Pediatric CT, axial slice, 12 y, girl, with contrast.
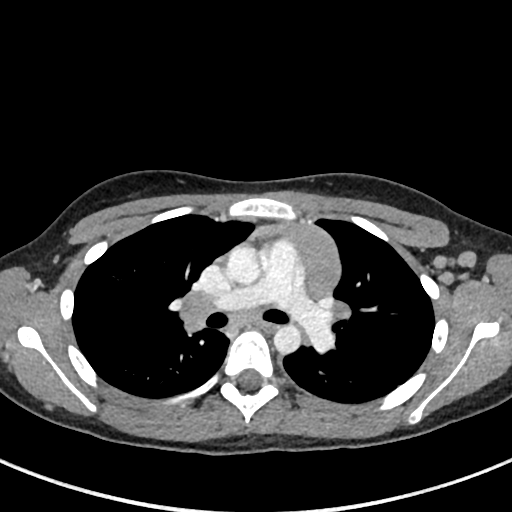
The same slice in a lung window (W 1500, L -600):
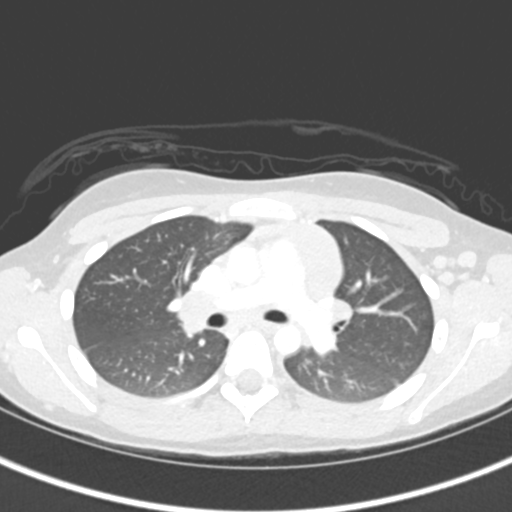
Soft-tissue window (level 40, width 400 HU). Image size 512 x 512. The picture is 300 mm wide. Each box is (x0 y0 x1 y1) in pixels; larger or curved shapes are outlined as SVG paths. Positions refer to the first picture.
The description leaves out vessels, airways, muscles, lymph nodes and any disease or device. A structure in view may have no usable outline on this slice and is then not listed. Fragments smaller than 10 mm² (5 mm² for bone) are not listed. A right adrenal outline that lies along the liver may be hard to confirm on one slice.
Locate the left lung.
Outline M320 220L348 222L388 244L417 277L431 303L433 332L425 357L403 382L373 399L344 402L322 397L299 385L284 367L285 358L300 348H312L321 356L334 350L336 332L333 326L352 314L351 307L334 295L342 277V261L336 241L319 225Z.
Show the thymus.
Outline M271 223L314 224L322 228L333 239L339 256L340 275L329 292L320 297L311 295L308 286V271L302 254L286 236L278 233L248 239L258 227Z.
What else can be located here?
- Right lung: outline M187 215L205 216L221 223L242 222L247 226L246 237L216 257L199 273L189 289L167 307L177 314L188 336L204 329L212 314H222L226 321L218 329L228 340L227 349L219 367L200 385L161 397L136 395L103 379L80 349L72 323L74 293L85 270L114 244L152 224Z
- Vertebral canal: (235 370 262 393)
- Esophagus: (251 320 275 335)
- Bone: outline M24 326L31 327L37 332L42 345L51 360L71 384L95 406L94 411L89 409L64 383L53 366L41 352L35 348L27 347L21 344L18 339L17 332L21 327Z; (60 290 73 319); outline M69 346H73L89 364L95 375V385H91L83 380L76 371L69 357Z; outline M102 242H105L107 245L104 252L93 261L86 263L84 261V258L87 252L96 244Z; (152 208 190 221); outline M214 377H216L215 382L204 392L194 396L183 397L174 401L181 396L193 392Z; outline M225 383H230L233 385L242 396H253L257 394L265 385L273 386L278 392L260 406L250 416L247 422L245 420V416L239 408L227 399L221 392V388Z; (225 331 272 377); (230 198 294 218); outline M353 217L363 218L372 223L385 234L387 239H384L360 226L352 220Z; outline M418 374H424L425 376L421 385L412 395L396 406L388 409H381L385 398L389 394Z; outline M481 322H497L499 325L498 332L494 336L480 338L473 345L465 361L454 376L427 402L421 412L420 418L415 422H411L410 420L415 419V417L411 416V414L451 374L461 361L469 347L475 327Z; (420 275 439 298); (432 320 448 352)
- Body surface (skin): outline M147 169L176 170L229 180H273L333 172L367 174L414 188L460 214L510 233V400L429 433L383 445L323 451L206 455L99 439L52 423L2 396L1 255L39 235L72 201L94 185L120 174Z